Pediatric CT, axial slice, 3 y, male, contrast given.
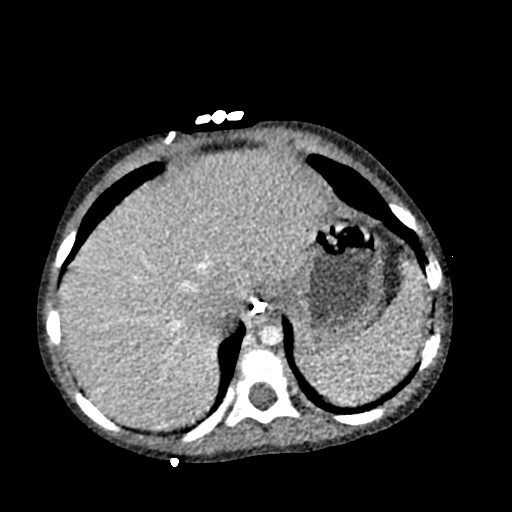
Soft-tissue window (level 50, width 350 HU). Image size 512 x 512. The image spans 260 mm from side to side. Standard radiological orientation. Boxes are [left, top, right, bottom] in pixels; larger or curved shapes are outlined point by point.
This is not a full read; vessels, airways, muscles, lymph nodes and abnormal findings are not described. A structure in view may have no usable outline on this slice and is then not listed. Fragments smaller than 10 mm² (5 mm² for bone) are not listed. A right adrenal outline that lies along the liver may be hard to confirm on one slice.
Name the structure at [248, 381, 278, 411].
Vertebral canal.
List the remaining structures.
Right lung: outline 151,164 160,165 162,170 133,189 116,204 95,226 71,257 72,249 82,220 97,198 127,174; [219, 334, 240, 390]
Left lung: [286, 329, 291, 354]; outline 311,156 321,156 345,166 365,180 381,197 391,213 413,233 415,248 391,229 383,220 341,197 327,179 311,164 309,161
Esophagus: [238, 290, 278, 327]
Liver: outline 250,146 279,148 299,156 329,186 340,210 315,226 307,259 283,294 254,288 245,295 217,344 217,391 209,409 197,423 175,430 120,425 88,399 72,374 58,307 62,280 95,228 150,179 197,156
Spleen: outline 403,251 419,267 429,297 427,330 421,352 405,375 383,395 356,406 334,403 313,387 294,355 332,350 374,324 400,289
Stomach: outline 344,213 366,222 381,242 385,254 384,306 379,316 357,335 325,351 301,352 296,349 295,325 286,296 308,261 312,237 318,225 326,218
Bone: [46, 311, 60, 343]; [56, 232, 74, 266]; outline 77,394 86,399 95,407 107,420 115,426 116,429 109,429 104,427 91,418 79,405 76,399; outline 230,388 234,392 233,397 225,407 220,419 215,425 203,435 195,439 185,440 184,438 188,433 194,430 209,418 221,406; outline 252,350 266,350 280,360 281,374 286,382 285,391 290,405 298,414 297,416 276,416 265,423 247,416 233,425 227,423 226,421 234,409 238,398 237,385 245,378 242,370 242,361 244,356 with a hole 256,381 269,383 279,398 265,411 256,409 247,398 249,387; outline 376,409 380,409 382,411 381,414 371,421 361,424 345,423 338,420 335,417 361,414; [391, 204, 416, 229]; [420, 335, 439, 369]; [426, 262, 441, 288]
Body surface (skin): outline 216,114 232,114 254,121 301,120 343,134 368,151 395,178 434,231 451,277 451,343 441,375 431,392 412,413 396,424 347,443 314,451 258,455 212,463 173,463 132,453 96,435 71,412 50,380 38,349 36,298 54,232 75,187 101,157 121,144 148,134 187,128